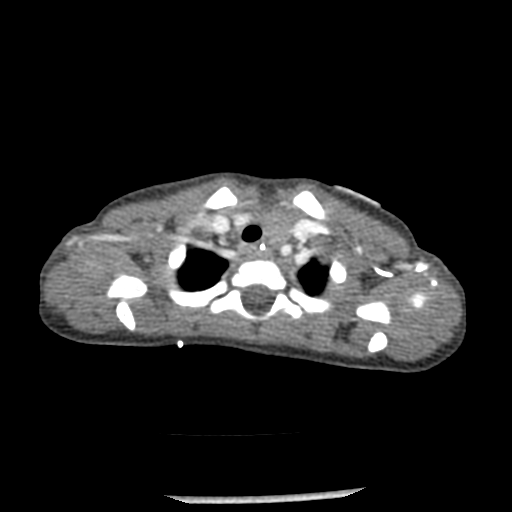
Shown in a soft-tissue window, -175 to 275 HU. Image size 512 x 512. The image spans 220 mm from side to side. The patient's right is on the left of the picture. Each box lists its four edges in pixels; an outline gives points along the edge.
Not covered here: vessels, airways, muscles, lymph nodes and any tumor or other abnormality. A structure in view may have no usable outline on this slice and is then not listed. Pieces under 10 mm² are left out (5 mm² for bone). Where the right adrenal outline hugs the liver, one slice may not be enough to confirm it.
Pediatric CT, axial slice, boy, younger than 2 years, contrast-enhanced.
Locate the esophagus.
At left=244, top=241, right=271, bottom=257.
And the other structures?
- Right lung: left=182, top=251, right=225, bottom=287
- Spinal canal: left=242, top=284, right=274, bottom=315
- Left lung: left=299, top=262, right=327, bottom=293
- Bones: outline (121, 275) (138, 278) (146, 286) (146, 290) (142, 295) (138, 297) (127, 298) (125, 300) (135, 323) (133, 329) (127, 327) (117, 316) (116, 308) (123, 299) (121, 297) (110, 297) (107, 294) (112, 283); left=168, top=244, right=185, bottom=269; outline (222, 281) (226, 284) (225, 291) (214, 296) (203, 306) (182, 306) (176, 303) (170, 295) (171, 290) (177, 290) (181, 292) (201, 292) (213, 287); left=205, top=186, right=237, bottom=209; outline (232, 290) (237, 290) (239, 292) (242, 307) (247, 313) (253, 316) (253, 318) (245, 317) (233, 309) (226, 309) (217, 313) (214, 313) (210, 309) (212, 303) (215, 300) (224, 297); left=232, top=260, right=285, bottom=289; outline (292, 289) (295, 289) (308, 297) (324, 300) (329, 304) (329, 306) (321, 312) (308, 312) (301, 306) (300, 309) (302, 312) (300, 316) (297, 318) (294, 318) (282, 309) (279, 309) (273, 314) (266, 317) (265, 316) (270, 311) (278, 294) (283, 294) (293, 304) (297, 306) (299, 305) (290, 296) (290, 292); outline (303, 191) (310, 192) (317, 200) (325, 213) (325, 216) (322, 219) (313, 217) (301, 208) (294, 205) (294, 197); left=330, top=260, right=346, bottom=283; left=356, top=302, right=389, bottom=323; left=368, top=332, right=387, bottom=351; left=411, top=294, right=425, bottom=307
- Skin surface: outline (214, 172) (309, 178) (350, 188) (380, 204) (396, 216) (459, 283) (465, 302) (465, 329) (457, 348) (446, 359) (426, 369) (382, 371) (210, 345) (98, 345) (65, 337) (46, 324) (40, 311) (42, 270) (50, 253) (71, 230) (129, 192)